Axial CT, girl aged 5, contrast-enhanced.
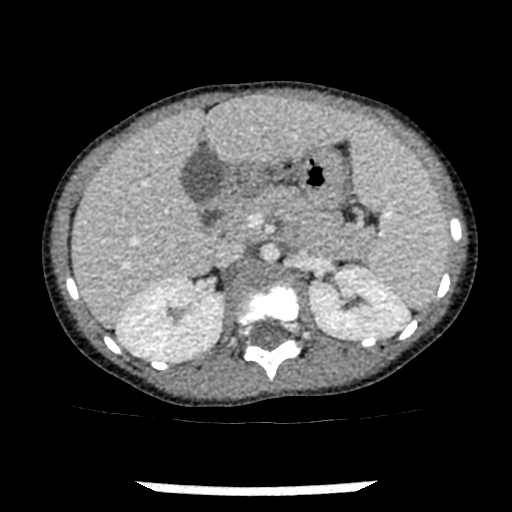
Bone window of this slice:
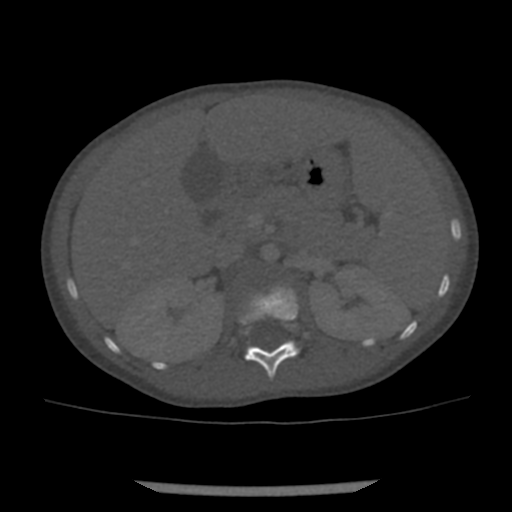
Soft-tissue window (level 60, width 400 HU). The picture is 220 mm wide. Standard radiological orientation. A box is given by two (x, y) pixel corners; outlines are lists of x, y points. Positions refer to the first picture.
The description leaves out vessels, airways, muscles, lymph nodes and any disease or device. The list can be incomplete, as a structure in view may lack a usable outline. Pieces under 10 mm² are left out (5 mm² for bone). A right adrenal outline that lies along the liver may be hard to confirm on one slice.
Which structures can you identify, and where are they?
- Liver: outline (244, 95) (296, 100) (365, 117) (344, 137) (307, 153) (277, 161) (227, 160) (211, 140) (200, 137) (183, 161) (177, 182) (192, 206) (198, 228) (216, 238) (213, 266) (203, 275) (174, 274) (142, 287) (122, 305) (113, 325) (110, 328) (103, 326) (82, 300) (71, 262) (72, 229) (88, 185) (117, 149) (136, 134) (184, 112) (207, 111) (224, 100)
- Right kidney: outline (175, 276) (187, 278) (199, 294) (221, 292) (224, 295) (219, 339) (204, 353) (184, 362) (137, 357) (116, 340) (114, 330) (118, 317) (142, 290)
- Gallbladder: outline (202, 139) (211, 143) (217, 157) (222, 161) (219, 181) (220, 191) (209, 201) (196, 203) (191, 200) (184, 191) (180, 183) (180, 176) (188, 157)
- Duodenum: outline (227, 164) (263, 166) (266, 171) (265, 187) (260, 194) (254, 197) (230, 200) (226, 207) (227, 216) (224, 226) (219, 231) (208, 231) (201, 227) (195, 211) (199, 207) (212, 203) (222, 193) (222, 172)
- Pancreas: outline (275, 184) (295, 186) (311, 207) (330, 211) (345, 228) (375, 228) (377, 235) (368, 250) (367, 260) (350, 259) (326, 251) (299, 236) (281, 218) (261, 212) (249, 213) (246, 221) (263, 234) (262, 241) (223, 241) (221, 236) (228, 222) (229, 203) (258, 198) (268, 186)
- Spinal canal: outline (265, 319) (274, 320) (278, 322) (285, 332) (282, 341) (271, 350) (264, 349) (257, 345) (253, 341) (251, 335) (254, 325) (257, 322)
- Stomach: outline (329, 146) (341, 151) (349, 168) (351, 194) (343, 206) (338, 208) (314, 207) (293, 183) (269, 180) (267, 174) (269, 163) (294, 160)
- Small intestine: (285, 227)-(308, 247)
- Left kidney: outline (350, 263) (366, 268) (405, 305) (409, 321) (401, 330) (384, 339) (369, 337) (352, 340) (330, 335) (317, 325) (309, 301) (311, 284) (315, 281) (328, 281) (340, 267)
- Spleen: outline (369, 119) (384, 123) (410, 149) (431, 181) (445, 214) (448, 229) (445, 264) (437, 291) (424, 309) (408, 305) (370, 269) (370, 252) (386, 231) (394, 210) (387, 209) (381, 213) (370, 210) (358, 199) (354, 189) (350, 138) (356, 127)
- Bones: (67, 280)-(77, 297); (105, 338)-(118, 351); (153, 361)-(165, 369); outline (276, 286) (285, 288) (295, 297) (298, 307) (295, 317) (290, 320) (282, 320) (266, 315) (246, 323) (242, 322) (241, 318) (248, 310) (248, 305) (251, 299) (257, 294) (268, 293); outline (287, 341) (292, 341) (296, 345) (298, 352) (295, 356) (285, 359) (277, 367) (275, 373) (271, 377) (267, 374) (261, 365) (245, 357) (246, 350) (250, 346) (256, 346) (267, 351) (271, 351); (401, 322)-(416, 337); (438, 276)-(449, 295); (450, 220)-(461, 239)
- Skin surface: outline (270, 80) (310, 82) (378, 100) (405, 114) (429, 135) (455, 169) (473, 211) (477, 261) (471, 288) (455, 319) (435, 341) (390, 375) (365, 387) (333, 395) (278, 398) (236, 407) (185, 407) (167, 403) (96, 365) (66, 334) (52, 306) (42, 266) (42, 235) (48, 207) (60, 179) (78, 154) (131, 114) (192, 88)